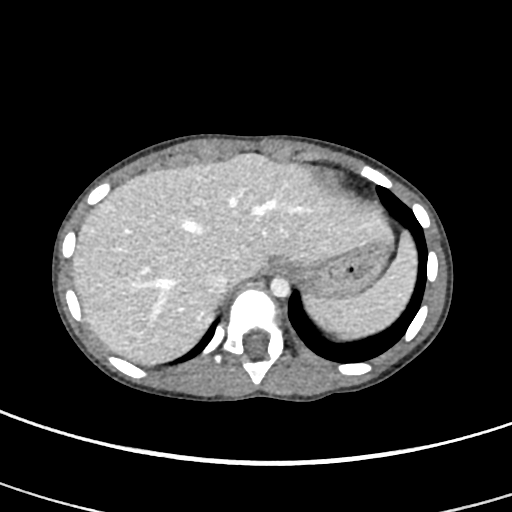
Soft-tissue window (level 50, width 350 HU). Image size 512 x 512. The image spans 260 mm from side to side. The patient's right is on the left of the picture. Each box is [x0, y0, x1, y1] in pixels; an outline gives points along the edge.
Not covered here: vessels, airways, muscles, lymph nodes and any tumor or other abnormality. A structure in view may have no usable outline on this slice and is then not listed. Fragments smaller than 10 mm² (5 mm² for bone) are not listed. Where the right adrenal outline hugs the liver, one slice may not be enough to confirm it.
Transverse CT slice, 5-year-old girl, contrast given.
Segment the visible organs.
Spinal canal: [244, 333, 266, 358]. Left lung at outline 380,187 388,190 408,208 421,227 427,254 421,300 401,336 380,353 360,361 329,359 309,347 292,324 288,314 292,298 297,303 302,319 318,340 332,348 336,346 347,348 385,335 406,313 416,293 420,275 418,243 412,230 382,202 377,190. The heart is at [324, 169, 337, 179]. The esophagus is at [266, 258, 288, 276]. Liver at outline 246,153 308,170 333,194 377,210 383,216 391,237 365,243 308,266 298,265 282,255 273,255 255,273 234,283 221,272 208,273 203,278 203,286 218,304 203,332 185,351 157,363 139,363 122,357 94,332 76,291 74,261 78,237 85,221 105,198 136,176 155,170 228,160. The spleen is at outline 404,231 408,232 413,243 416,272 409,298 398,315 380,330 358,338 338,337 322,328 308,311 303,297 308,295 346,300 363,293 373,286 396,260 400,237. Stomach at outline 392,240 394,241 393,248 383,268 362,291 346,298 333,298 314,295 308,290 306,273 317,264 375,242. The bones are at [62, 232, 75, 257]; [66, 290, 80, 320]; [88, 184, 109, 204]; [109, 357, 144, 378]; [204, 326, 223, 353]; outline 247,290 263,292 272,302 274,306 272,321 280,331 282,339 281,352 258,383 252,380 244,364 270,360 268,345 271,334 262,327 251,327 242,334 243,350 240,354 224,347 228,339 228,326 232,306 238,296; [339, 363, 370, 374]; [361, 166, 391, 187]; [406, 306, 427, 340]; [413, 204, 429, 227]; [427, 252, 437, 281]. Skin surface: outline 203,133 296,135 332,142 377,160 419,191 441,223 452,263 449,309 433,340 385,379 358,391 311,401 172,399 130,388 99,369 74,342 56,307 52,288 52,256 58,230 78,196 105,170 153,144.